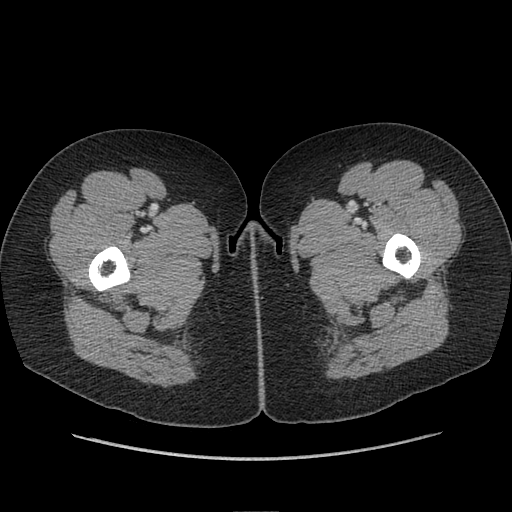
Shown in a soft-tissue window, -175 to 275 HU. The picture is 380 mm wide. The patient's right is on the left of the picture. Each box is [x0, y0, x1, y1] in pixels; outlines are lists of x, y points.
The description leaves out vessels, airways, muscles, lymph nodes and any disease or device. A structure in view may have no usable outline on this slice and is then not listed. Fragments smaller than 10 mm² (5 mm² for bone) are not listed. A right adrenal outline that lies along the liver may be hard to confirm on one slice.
Transverse CT slice, 15-year-old girl, with intravenous and oral contrast.
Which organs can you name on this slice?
Right proximal femur and left proximal femur.
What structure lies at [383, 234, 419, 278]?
Left proximal femur.
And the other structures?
- Right proximal femur: [88, 247, 129, 290]; about 7.0 cm² on this slice
- Outer skin contour: outline 376,122 414,126 455,147 483,179 510,229 510,293 493,349 481,366 382,411 356,419 332,423 282,423 260,415 228,427 177,427 145,421 84,399 38,375 24,362 1,292 1,238 34,177 62,149 92,134 127,128 189,138 214,151 231,167 245,193 249,210 254,214 268,172 288,150 324,132